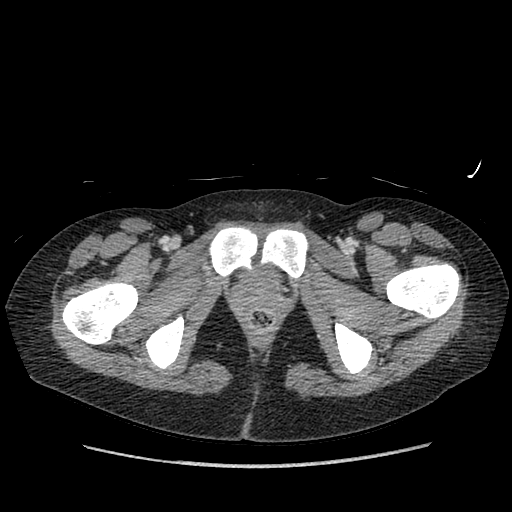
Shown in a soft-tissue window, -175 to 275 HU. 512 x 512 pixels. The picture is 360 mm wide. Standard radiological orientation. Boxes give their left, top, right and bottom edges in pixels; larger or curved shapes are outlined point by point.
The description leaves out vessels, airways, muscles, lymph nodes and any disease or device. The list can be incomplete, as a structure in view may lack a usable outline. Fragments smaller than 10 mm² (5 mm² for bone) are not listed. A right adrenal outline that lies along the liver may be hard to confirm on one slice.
Axial CT, 13 y, girl, with intravenous and oral contrast.
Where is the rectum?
At left=247, top=307, right=276, bottom=339.
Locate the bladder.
At left=237, top=265, right=281, bottom=293.
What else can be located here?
- Upper right femur: outline (116, 284) (126, 284) (135, 290) (135, 307) (113, 326) (107, 341) (92, 344) (82, 340) (67, 327) (64, 321) (63, 313) (66, 305) (70, 300) (84, 293)
- Upper left femur: outline (439, 264) (451, 266) (457, 274) (455, 297) (451, 305) (443, 313) (436, 317) (427, 317) (417, 311) (397, 305) (388, 298) (387, 286) (394, 277) (410, 270)
- Remaining bones: left=146, top=317, right=184, bottom=368; left=210, top=227, right=257, bottom=276; left=261, top=229, right=307, bottom=278; left=335, top=323, right=372, bottom=373
- Body surface (skin): outline (243, 188) (301, 190) (344, 204) (379, 196) (408, 198) (442, 210) (466, 224) (492, 252) (509, 286) (509, 298) (499, 332) (484, 367) (430, 404) (389, 423) (348, 435) (279, 445) (215, 441) (161, 431) (77, 401) (32, 377) (16, 344) (7, 304) (19, 274) (44, 244) (69, 225) (107, 210) (169, 208) (212, 192)